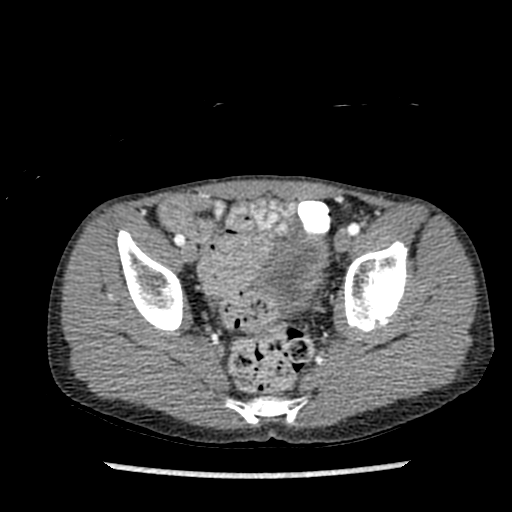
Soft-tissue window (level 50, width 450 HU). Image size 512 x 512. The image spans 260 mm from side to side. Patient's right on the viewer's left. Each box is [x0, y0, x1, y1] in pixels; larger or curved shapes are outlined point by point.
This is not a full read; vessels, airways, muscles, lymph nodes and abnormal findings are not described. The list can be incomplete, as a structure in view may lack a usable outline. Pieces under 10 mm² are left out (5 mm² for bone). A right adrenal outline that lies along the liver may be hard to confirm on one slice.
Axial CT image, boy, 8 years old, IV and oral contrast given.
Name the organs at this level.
Small bowel, bladder and rectum.
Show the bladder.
Outline 297,233 322,236 325,240 326,251 323,265 306,298 297,305 291,305 280,295 254,287 254,283 279,244 285,238.
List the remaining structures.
Small bowel: outline 175,192 192,192 219,200 260,197 319,199 342,204 346,211 325,231 293,231 284,235 246,281 230,292 213,296 204,290 200,279 197,243 183,233 167,229 158,218 158,203
Rectum: outline 247,296 262,296 273,302 315,342 314,364 292,389 249,391 232,376 220,317 229,303
Bone: outline 123,230 150,259 168,269 176,277 181,289 182,310 181,322 175,329 161,329 155,326 142,315 134,303 118,249 118,235; outline 301,397 304,399 304,403 301,406 296,407 297,412 291,421 289,421 284,414 279,414 259,415 254,423 250,423 239,412 227,405 227,402 229,400 250,405 257,399 282,401 293,400 295,398; outline 396,242 403,245 406,256 405,284 395,311 385,323 377,323 367,331 351,325 346,316 344,298 346,275 350,266 364,254 383,250
Body surface (skin): outline 249,174 308,176 404,194 433,204 455,220 471,240 479,258 493,332 491,353 474,385 427,417 368,439 337,445 275,441 194,442 121,421 68,397 57,385 50,369 47,318 58,263 80,223 97,206 118,196 197,180